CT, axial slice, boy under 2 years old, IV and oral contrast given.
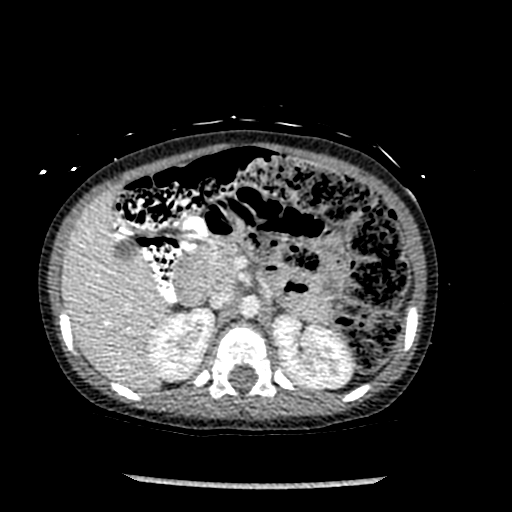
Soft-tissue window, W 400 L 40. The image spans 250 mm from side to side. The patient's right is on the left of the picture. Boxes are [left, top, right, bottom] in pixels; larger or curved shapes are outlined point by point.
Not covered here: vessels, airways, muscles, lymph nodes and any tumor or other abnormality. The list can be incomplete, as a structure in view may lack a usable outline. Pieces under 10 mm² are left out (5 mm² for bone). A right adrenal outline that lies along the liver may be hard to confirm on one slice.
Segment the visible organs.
Liver: outline 118,184 107,209 109,253 117,262 126,264 140,256 159,297 171,308 154,325 145,345 147,365 161,382 157,391 134,390 96,369 77,344 62,297 62,263 70,231 90,201
Large intestine: outline 241,144 265,146 348,172 378,191 396,211 407,243 412,279 401,309 404,320 401,341 388,362 375,373 361,375 356,372 348,347 330,327 330,316 343,295 349,276 349,253 345,229 317,213 302,210 252,184 242,183 231,193 211,200 198,214 183,216 175,225 181,252 171,276 177,300 172,306 154,285 136,241 128,236 114,240 109,209 121,186 179,162
Gallbladder: [112, 237, 138, 262]
Right kidney: outline 195,308 209,308 214,316 213,330 201,363 192,375 182,381 163,380 154,373 147,358 150,338 155,328 166,316
Duodenum: [173, 244, 216, 306]; [256, 260, 282, 295]
Small intestine: outline 243,184 301,211 316,214 341,230 347,256 347,276 341,295 329,313 327,325 304,321 276,303 284,278 283,264 279,259 264,258 254,263 239,242 219,247 214,242 207,242 182,250 176,229 178,222 186,216 198,216 210,202 231,195
Pancreas: [209, 244, 244, 291]
Spinal canal: [227, 362, 258, 391]
Left kidney: outline 279,314 292,316 302,327 306,324 316,325 335,334 351,358 353,374 349,381 335,389 310,390 290,380 280,364 272,333 272,320
Skeleton: [60, 314, 72, 349]; [112, 383, 139, 399]; [194, 370, 209, 385]; outline 235,327 249,328 263,339 266,354 264,358 269,361 270,383 275,389 272,396 250,393 259,376 255,368 243,360 235,363 227,374 227,381 235,394 225,393 219,397 212,396 209,389 214,383 212,368 214,361 218,358 217,349 222,338; [274, 369, 293, 389]; [343, 385, 369, 401]; [405, 308, 417, 349]
Outer skin contour: outline 229,128 313,134 352,145 388,168 417,201 429,228 437,260 438,291 433,329 415,375 401,394 381,411 361,419 303,431 186,429 101,408 81,395 61,369 46,335 38,296 42,247 61,206 90,175 124,154 183,134